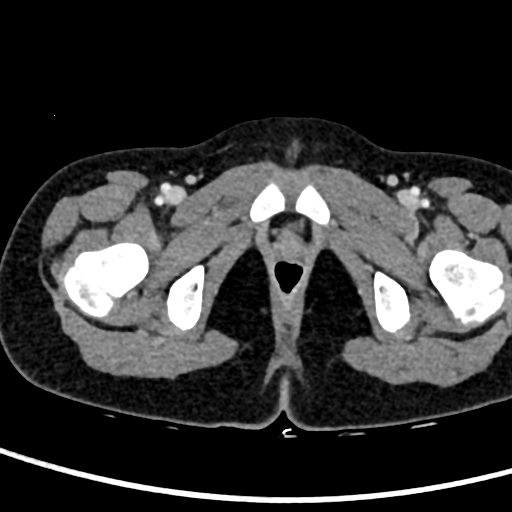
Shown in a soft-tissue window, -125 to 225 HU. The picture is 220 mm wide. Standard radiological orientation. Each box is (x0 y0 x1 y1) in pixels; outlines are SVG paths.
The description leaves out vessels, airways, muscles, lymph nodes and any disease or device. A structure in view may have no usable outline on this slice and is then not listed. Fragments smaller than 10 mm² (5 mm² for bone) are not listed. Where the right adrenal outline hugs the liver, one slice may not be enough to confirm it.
Pediatric CT, axial slice, girl aged 6, with contrast.
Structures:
The right proximal femur is at outline M122 244H134L144 250L147 258V270L144 276L121 295L107 291L106 294L112 304L106 313L98 315L84 310L68 292L66 286L68 272L80 255L99 252Z; 7.2 cm². Rectum: (271 258 305 307); 2.2 cm². Left proximal femur: outline M443 251L458 252L476 262L490 264L501 273L502 280L499 288L503 292V298L499 307L490 315L468 322H463L454 316L430 276L432 262Z; 6.9 cm². Other bones at (167 266 204 330); (250 184 284 221); (296 186 329 224); (374 272 409 332). The skin surface is at outline M273 116L322 118L343 124L390 148L462 154L510 166V401L427 425L385 427L356 434L307 431L283 424L260 429L180 427L109 413L49 393L23 377L1 354V245L28 201L54 172L92 154L126 148L191 144L235 124Z.